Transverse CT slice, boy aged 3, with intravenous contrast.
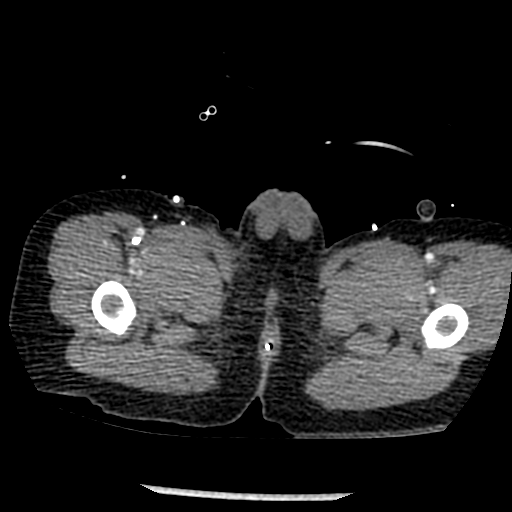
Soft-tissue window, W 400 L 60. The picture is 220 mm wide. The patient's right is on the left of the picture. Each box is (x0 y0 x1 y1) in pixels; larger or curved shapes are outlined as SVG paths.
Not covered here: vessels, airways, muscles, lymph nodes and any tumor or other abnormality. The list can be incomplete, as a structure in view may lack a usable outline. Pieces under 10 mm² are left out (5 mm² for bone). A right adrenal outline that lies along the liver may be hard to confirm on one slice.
On this slice:
- Gonads (testes): (254 206 280 239); (287 210 311 240); 2.5 cm²
- Bones: (91 281 135 334); (421 303 468 348)
- Skin surface: outline M114 188L174 195L226 221L236 218L260 194L286 190L305 199L325 229L334 236H345L398 219L424 206L455 216L496 222L510 228V305L489 359L472 391L445 425L428 433L383 438L312 439L294 436L257 413H248L215 428H189L116 417L80 399L50 393L40 387L24 363L10 320L20 256L36 221L66 198Z